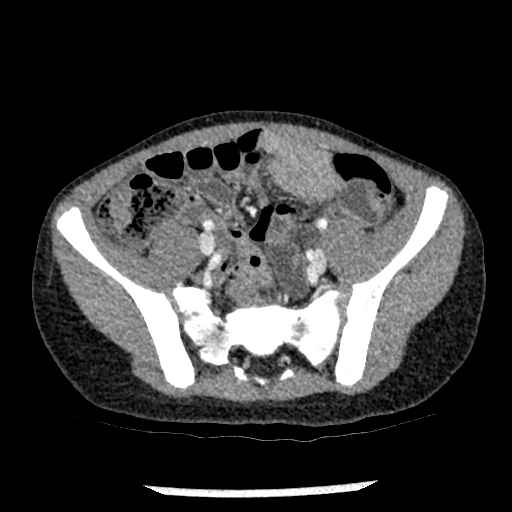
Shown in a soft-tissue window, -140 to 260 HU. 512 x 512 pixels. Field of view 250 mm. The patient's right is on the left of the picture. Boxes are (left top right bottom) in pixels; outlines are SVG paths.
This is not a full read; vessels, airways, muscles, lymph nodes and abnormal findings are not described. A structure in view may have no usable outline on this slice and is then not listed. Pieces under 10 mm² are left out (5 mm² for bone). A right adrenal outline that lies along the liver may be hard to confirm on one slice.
Axial CT, female, 8 years old, contrast-enhanced.
Anatomy:
Small intestine: outline M255 127L319 146L330 153L331 165L341 181L359 179L371 185L370 203L379 221L377 226L366 228L352 219L324 216L313 221L318 242L303 250L304 272L310 288L297 300H291L275 288L276 275L264 246L278 204H289L298 211L305 210L308 204L274 183L268 168L273 160L270 153L262 156L257 167L268 201L259 207L258 195L248 182H242L237 189L235 205L246 228L234 219L230 209L200 196L232 227L244 230L236 245V261L228 268L223 286L218 290L214 288L212 271L221 263L223 254L215 250L216 220L207 217L198 227L180 223L178 220L186 211L183 188L174 181L154 176L141 166L154 154L226 140Z
Large intestine: outline M140 170L157 180L177 184L184 197L181 216L160 227L146 249L130 247L112 239L99 229L95 220L96 209L103 196L129 174Z; outline M270 201H273L275 206L261 251L273 271V283L252 299H234L226 291V276L240 260L238 255L240 241L256 221L260 210Z; outline M335 153L363 154L373 159L387 173L394 188V206L390 215L380 217L377 214L372 203L374 186L370 181L360 177H354L345 181L341 179L332 161V156Z
Skeleton: outline M72 207L79 210L91 241L113 268L135 284L164 294L169 301L178 319L181 342L193 368L194 380L191 384L184 388L176 387L165 378L152 337L133 298L118 281L82 255L57 228L58 219Z; outline M177 287L199 290L209 301L207 306L213 315L223 321L228 314L241 308L276 305L303 309L317 297L333 290L339 293L334 300L339 315L336 339L329 353L315 365L296 345L285 341L270 353L263 354L254 353L241 343L233 344L227 351L228 363L215 364L200 356L199 351L203 347L197 345L184 328L190 315L180 310L172 293Z; (234 367 246 379); (283 371 290 377); outline M432 186L447 194L442 218L433 235L392 276L384 288L372 326L362 376L351 385L342 384L336 380L335 369L342 330L347 322L346 307L352 294V286L372 278L401 251L417 224L426 190Z
Outer skin contour: outline M233 110L284 111L327 120L435 169L462 194L477 222L483 243L486 278L483 311L468 356L449 380L422 403L391 415L333 427L162 423L97 407L74 389L55 364L40 335L32 301V271L38 235L54 198L88 170L174 124L204 114Z